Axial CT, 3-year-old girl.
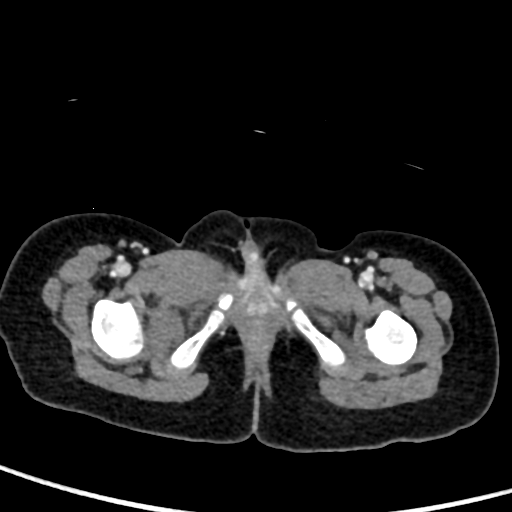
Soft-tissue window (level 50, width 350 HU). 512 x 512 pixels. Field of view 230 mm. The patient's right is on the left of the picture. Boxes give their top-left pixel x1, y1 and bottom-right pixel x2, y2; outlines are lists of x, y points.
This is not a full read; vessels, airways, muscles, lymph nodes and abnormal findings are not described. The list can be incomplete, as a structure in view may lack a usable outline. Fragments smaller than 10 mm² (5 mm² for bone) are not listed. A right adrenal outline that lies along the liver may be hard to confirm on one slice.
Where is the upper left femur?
Outline [383, 310, 389, 310, 396, 314, 408, 323, 416, 334, 416, 346, 412, 355, 406, 361, 396, 365, 381, 361, 370, 351, 366, 343, 366, 330, 376, 322, 376, 319]; area 4.1 cm².
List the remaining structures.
Upper right femur: outline [99, 300, 111, 300, 117, 303, 127, 302, 132, 305, 142, 331, 142, 347, 137, 354, 130, 357, 116, 358, 107, 354, 97, 344, 91, 332, 91, 321, 94, 307]; area 5.0 cm²
Remaining bones: outline [217, 311, 221, 312, 222, 318, 217, 326, 204, 340, 193, 360, 188, 365, 183, 367, 175, 365, 172, 361, 172, 356, 176, 350, 184, 342, 200, 332, 206, 326, 210, 317]; x1=220 y1=296 x2=231 y2=309; x1=287 y1=303 x2=293 y2=308; outline [298, 310, 303, 313, 316, 330, 333, 342, 339, 348, 343, 356, 343, 359, 340, 363, 332, 364, 322, 358, 313, 342, 297, 325, 294, 318, 294, 314]
Body surface (skin): outline [219, 211, 292, 220, 308, 228, 324, 243, 334, 246, 364, 232, 391, 230, 423, 236, 453, 252, 482, 288, 497, 333, 497, 385, 484, 414, 465, 429, 432, 441, 360, 451, 296, 453, 251, 441, 205, 444, 147, 435, 50, 407, 25, 390, 1, 348, 0, 284, 1, 272, 35, 230, 71, 214, 109, 213, 177, 234, 201, 218]